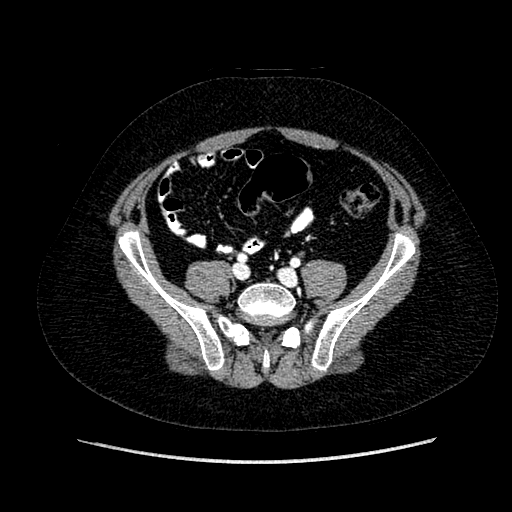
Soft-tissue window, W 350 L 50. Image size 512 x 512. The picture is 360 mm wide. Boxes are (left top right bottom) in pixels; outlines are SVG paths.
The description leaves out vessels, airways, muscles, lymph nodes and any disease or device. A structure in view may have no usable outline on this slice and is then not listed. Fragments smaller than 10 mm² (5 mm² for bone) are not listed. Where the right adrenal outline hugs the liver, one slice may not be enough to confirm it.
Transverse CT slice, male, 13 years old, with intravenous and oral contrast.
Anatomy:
Small intestine at outline M177 160L181 163L182 171L173 172L170 175L171 191L186 202L184 208L178 215L179 221L183 227L189 228V232L191 234H204L206 236V242L203 248L192 245L174 234L168 226L159 204L158 187L160 180L166 170Z; outline M205 154L216 155V159L213 166L207 170L199 169L186 159L189 156Z; (213 243 234 254); outline M229 148H259L263 153L256 159L252 165L248 166L244 162L245 157L243 154L233 161L225 162L221 160L219 155L220 151Z; outline M248 237L256 238L262 241L264 244L257 252L252 255L246 253L240 248Z; outline M307 208L312 212L313 218L306 225L292 233L291 225Z; about 16.0 cm² on this slice. Large intestine: outline M276 151H289L304 159L313 170L314 183L304 193L286 201L280 203L263 201L255 215L246 216L237 207L238 190L249 178L261 158Z; outline M368 181L375 182L380 185L383 190V195L372 205L363 217L358 218L352 216L341 206L337 199V196L344 190Z; about 21.5 cm² on this slice. The skeleton is at outline M127 232L137 233L147 268L157 284L175 300L188 306L200 308L205 312L221 348L223 361L220 367L217 369L210 368L203 356L196 333L190 324L139 272L122 250L119 240Z; outline M221 318L226 319L232 325L239 324L243 326L248 334L247 342L242 345H239L236 343L232 336L222 332L220 329L219 322Z; outline M266 283L278 284L291 295L294 303L288 312L280 316H276L271 313H249L241 307L239 298L245 290L253 285Z; (264 354 269 366); outline M289 328H295L299 333V343L295 347L283 344L284 334Z; outline M398 234L406 237L413 244V253L347 321L333 344L331 360L325 368L319 369L315 367L312 363L314 351L328 315L333 310L358 300L374 286L388 265L394 240Z. Outer skin contour at outline M276 74L326 78L367 94L401 120L431 155L475 227L495 274L497 317L483 358L457 387L420 407L366 425L323 431L264 435L189 429L144 417L103 399L64 369L42 332L36 292L40 269L50 246L101 156L139 114L177 90L203 80L218 76Z.